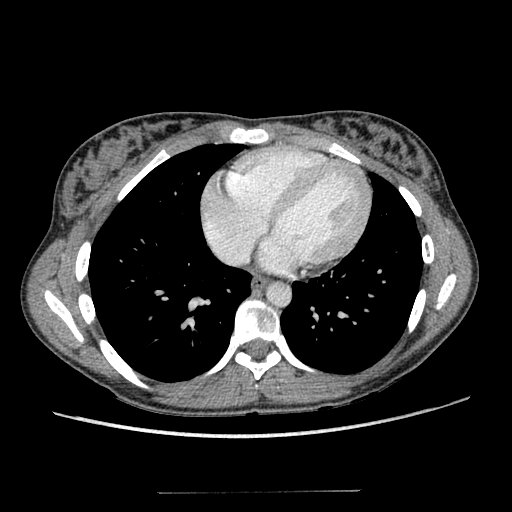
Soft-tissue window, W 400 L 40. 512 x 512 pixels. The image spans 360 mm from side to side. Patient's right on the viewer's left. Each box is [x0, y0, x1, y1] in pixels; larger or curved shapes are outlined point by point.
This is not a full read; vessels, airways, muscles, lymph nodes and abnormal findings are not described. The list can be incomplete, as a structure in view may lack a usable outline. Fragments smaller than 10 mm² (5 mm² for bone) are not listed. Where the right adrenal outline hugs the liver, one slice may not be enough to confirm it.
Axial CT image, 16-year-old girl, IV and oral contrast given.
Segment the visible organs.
Spinal canal at outline 257,338 262,339 270,349 269,352 259,357 253,356 247,352 247,345 252,340. Right lung: outline 232,144 240,149 222,163 203,185 199,195 199,224 209,255 221,264 249,275 248,293 235,306 227,345 213,364 186,378 168,380 154,377 129,363 104,329 96,311 90,281 92,247 116,208 154,169 200,146 with a hole 156,288 166,291 169,297 166,302 153,295 with a hole 197,294 208,297 212,302 197,310 198,332 193,335 188,330 181,331 179,323 184,317 187,301. Left lung at outline 373,176 390,184 413,215 421,252 417,290 403,330 382,356 357,371 326,371 309,365 294,353 282,330 281,317 292,302 297,284 331,278 338,265 358,244 372,212 with a hole 311,306 320,316 317,322 311,317 with a hole 340,309 350,316 339,319 336,313. Heart at outline 275,144 298,145 354,163 363,170 372,187 369,216 354,246 335,265 306,279 261,275 223,262 209,248 201,226 200,199 210,177 243,150. Esophagus: [253, 276, 265, 289]. The right breast is at outline 176,112 211,113 224,119 188,129 167,140 106,191 86,213 59,225 51,224 56,183 65,163 82,143 130,118. Left breast: outline 348,110 388,118 409,129 425,144 439,167 447,189 450,201 450,214 447,218 432,197 403,174 336,137 298,125 284,117. Bones: outline 46,291 49,291 56,297 70,313 75,326 83,338 81,341 74,335 67,324 50,308 44,295; outline 85,243 88,243 90,246 87,270 82,278 78,279 75,274 75,262 80,248; outline 82,295 86,295 91,299 94,308 94,315 88,323 84,319 79,309 78,300; outline 103,340 112,347 145,387 133,383 111,365 101,350 100,343; outline 162,150 164,150 169,156 144,175 120,199 118,196 122,188; outline 246,301 251,301 254,304 248,307 242,314 242,328 249,333 260,332 263,334 267,334 272,332 278,323 279,334 283,337 289,351 308,369 299,368 291,364 272,339 265,340 259,337 255,337 239,344 235,348 225,365 217,371 210,373 210,371 226,353 230,345 231,338 235,333 236,313 239,307; outline 238,128 243,129 245,131 261,129 268,136 267,139 258,143 250,141 233,141 230,138 231,134 234,130; outline 274,351 276,351 280,355 280,359 274,365 268,368 258,379 254,377 253,372 249,368 243,366 235,360 236,355 242,352 247,354 252,362 263,363 266,361 267,356; outline 334,143 355,156 359,160 359,162 353,162 331,152 329,149 331,145; outline 400,187 405,188 417,200 421,208 421,213 419,215 414,213 401,194 399,190; outline 421,290 423,290 426,295 423,309 414,328 410,330 408,325 410,314 416,297; outline 427,235 431,238 434,248 433,259 430,262 426,262 422,256 422,240; outline 452,274 455,276 453,287 449,293 445,304 438,308 436,307 437,295 446,279. Skin surface: outline 330,110 379,114 415,133 435,157 475,250 477,288 467,312 445,340 410,373 376,393 338,407 297,413 185,417 148,411 120,400 63,362 35,335 22,310 22,279 50,225 54,191 62,168 83,142 117,122 158,112 215,112 243,118 267,118.